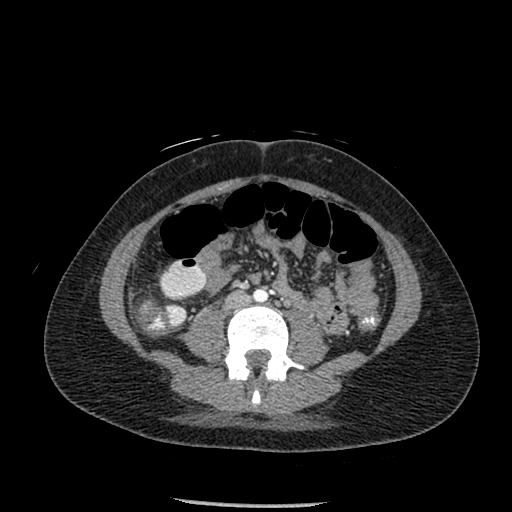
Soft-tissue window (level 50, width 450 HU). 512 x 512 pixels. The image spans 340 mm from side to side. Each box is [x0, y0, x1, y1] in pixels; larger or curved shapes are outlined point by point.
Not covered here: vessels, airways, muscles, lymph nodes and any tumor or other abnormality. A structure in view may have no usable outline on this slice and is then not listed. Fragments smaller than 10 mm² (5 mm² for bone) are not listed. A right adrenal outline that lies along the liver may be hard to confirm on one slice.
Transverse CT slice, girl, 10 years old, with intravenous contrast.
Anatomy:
[{"structure": "small intestine", "location": ["outline 228,232 232,232 235,235 230,250 224,251 221,254 223,267 226,270 233,265 238,265 239,267 230,281 210,296 206,293 206,288 208,285 208,274 200,262 199,257 207,247", "outline 263,180 282,182 340,204 362,217 377,233 379,246 371,267 371,274 377,280 374,288 377,304 356,313 339,334 325,331 311,312 299,309 274,289 270,282 278,268 277,259 254,240 247,228 230,228 226,223 221,206 225,197 244,185", "[246, 272, 261, 285]"], "area": "70.0 cm²"},
{"structure": "large intestine", "location": ["outline 198,202 208,202 218,207 226,231 197,256 206,283 197,294 185,300 183,324 165,335 151,338 138,321 136,309 146,296 157,300 160,298 160,276 171,261 160,242 159,225 174,211", "[358, 310, 379, 332]"], "area": "28.4 cm²"},
{"structure": "bones", "location": ["outline 254,306 263,306 280,314 287,329 286,355 294,363 303,367 290,366 286,370 283,380 267,377 265,373 271,354 265,348 251,349 244,354 246,367 249,370 245,379 229,377 226,363 229,352 228,326 237,310", "[252, 391, 260, 403]"]},
{"structure": "skin surface", "location": ["outline 281,138 308,138 324,142 372,168 410,202 445,250 467,291 479,335 477,370 458,408 432,429 392,443 340,451 275,453 165,443 112,425 71,403 55,386 46,367 44,328 50,303 64,272 102,217 140,177 186,150 218,140 266,141"]}]